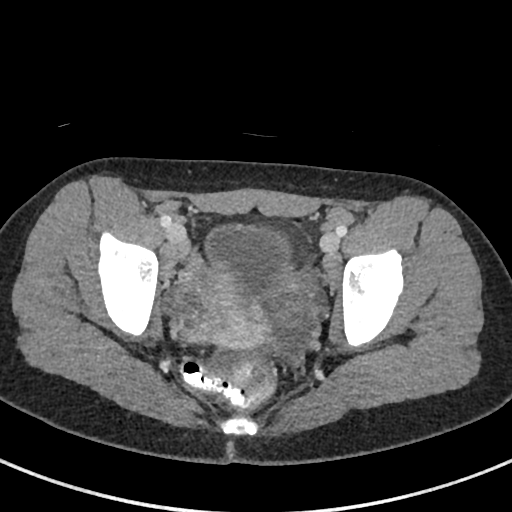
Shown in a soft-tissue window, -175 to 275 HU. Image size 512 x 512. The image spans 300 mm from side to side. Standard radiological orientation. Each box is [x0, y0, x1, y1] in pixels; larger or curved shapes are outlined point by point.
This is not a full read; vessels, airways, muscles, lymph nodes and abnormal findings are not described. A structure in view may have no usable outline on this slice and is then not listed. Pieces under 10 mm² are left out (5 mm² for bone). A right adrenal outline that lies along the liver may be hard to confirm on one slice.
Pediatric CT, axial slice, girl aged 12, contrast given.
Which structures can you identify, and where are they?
| Organ or tissue | Where |
|---|---|
| Urinary bladder | outline 228,222 258,225 279,231 291,242 290,259 282,278 272,291 260,300 250,299 230,274 214,267 207,259 204,244 206,234 214,226 |
| Rectum | outline 185,354 195,356 219,369 229,368 253,356 268,358 273,361 277,373 276,391 258,411 253,413 242,411 218,395 200,391 186,384 177,369 178,359 |
| Uterus and cervix | outline 205,268 215,270 230,278 243,296 251,304 261,309 266,319 266,328 263,337 257,344 244,349 226,349 213,339 203,285 |
| Gonads (ovaries) | outline 195,255 199,255 203,262 201,285 207,328 211,340 206,345 186,345 177,341 170,309 170,295 180,270; outline 291,270 318,282 326,294 325,305 311,327 303,358 296,367 279,360 268,348 266,337 269,321 264,310 264,303 |
| Bones | outline 104,233 122,242 146,248 157,259 157,278 151,311 145,328 137,335 116,325 104,302 98,272 100,239; [223, 418, 255, 433]; outline 389,250 396,251 401,257 401,291 381,331 370,340 353,345 348,341 344,330 344,269 355,256 379,254 |
| Skin surface | outline 120,156 274,162 383,172 414,178 434,187 482,231 510,270 510,402 473,423 396,449 338,461 275,467 203,465 132,453 66,433 1,403 1,223 65,171 91,160 |